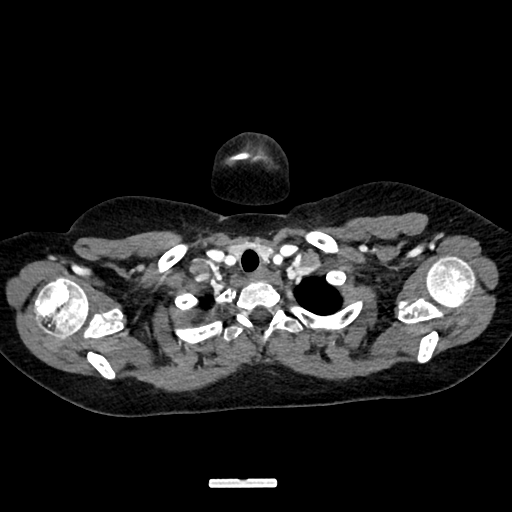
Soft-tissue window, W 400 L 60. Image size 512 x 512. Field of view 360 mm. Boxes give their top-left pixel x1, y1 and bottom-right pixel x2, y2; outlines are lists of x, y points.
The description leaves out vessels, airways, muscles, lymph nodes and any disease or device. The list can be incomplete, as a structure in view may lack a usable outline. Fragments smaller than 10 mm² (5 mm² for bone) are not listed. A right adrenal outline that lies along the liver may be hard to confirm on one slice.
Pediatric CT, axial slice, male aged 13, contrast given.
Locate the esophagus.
At x1=252 y1=265 x2=268 y2=278.
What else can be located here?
- Right lung: x1=198 y1=294 x2=213 y2=312
- Spinal canal: x1=250 y1=306 x2=270 y2=325
- Left lung: x1=296 y1=278 x2=339 y2=313
- Bones: x1=34 y1=278 x2=87 y2=337; x1=84 y1=309 x2=123 y2=337; outline [89, 352, 102, 356, 110, 365, 110, 367, 113, 370, 114, 376, 108, 378, 102, 375, 89, 362, 87, 358]; outline [177, 245, 185, 246, 186, 249, 184, 254, 165, 271, 160, 271, 158, 261, 168, 250]; x1=175 y1=293 x2=196 y2=309; outline [217, 321, 221, 323, 221, 330, 219, 332, 194, 343, 190, 343, 182, 339, 176, 332, 179, 329, 198, 328]; x1=216 y1=289 x2=235 y2=302; x1=224 y1=326 x2=241 y2=341; x1=235 y1=154 x2=246 y2=158; x1=237 y1=282 x2=279 y2=309; x1=237 y1=312 x2=251 y2=326; outline [278, 310, 281, 310, 288, 318, 296, 320, 302, 328, 299, 331, 295, 332, 288, 331, 286, 329, 278, 329, 274, 325, 271, 332, 265, 337, 265, 333, 270, 326, 270, 323, 275, 313]; outline [355, 302, 361, 302, 361, 308, 358, 314, 348, 324, 338, 329, 325, 327, 308, 328, 292, 311, 292, 308, 300, 307, 317, 316, 331, 316]; x1=306 y1=231 x2=337 y2=252; x1=326 y1=271 x2=345 y2=284; x1=398 y1=298 x2=441 y2=323; x1=418 y1=331 x2=438 y2=361; x1=427 y1=257 x2=473 y2=307
- Skin surface: outline [244, 133, 268, 136, 284, 152, 289, 170, 289, 191, 282, 204, 284, 208, 360, 184, 389, 181, 454, 200, 510, 230, 510, 341, 462, 381, 427, 395, 305, 407, 260, 407, 139, 417, 106, 415, 75, 405, 44, 388, 1, 356, 2, 238, 31, 231, 61, 232, 97, 204, 124, 196, 162, 198, 228, 212, 232, 207, 212, 188, 212, 167, 222, 145]